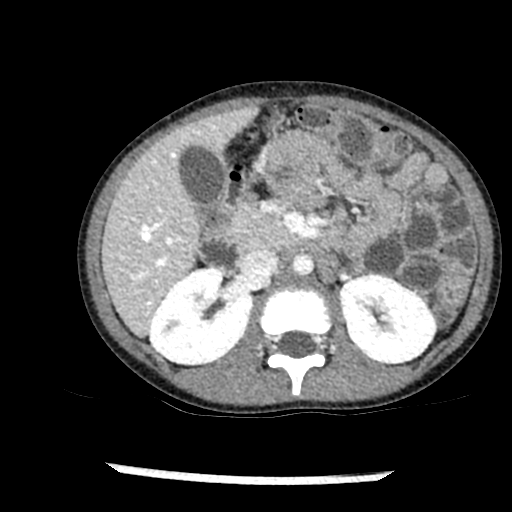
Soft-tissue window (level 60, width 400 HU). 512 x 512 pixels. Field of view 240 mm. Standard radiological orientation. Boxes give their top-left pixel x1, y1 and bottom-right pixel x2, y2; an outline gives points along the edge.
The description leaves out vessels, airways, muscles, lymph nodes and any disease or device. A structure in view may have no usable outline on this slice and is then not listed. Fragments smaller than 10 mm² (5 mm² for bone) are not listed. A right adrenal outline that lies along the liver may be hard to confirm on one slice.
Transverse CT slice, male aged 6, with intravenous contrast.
On this slice:
The liver is at outline [243, 107, 253, 107, 254, 114, 217, 152, 194, 141, 184, 144, 176, 154, 178, 184, 199, 217, 197, 255, 193, 265, 157, 304, 146, 335, 138, 337, 119, 315, 104, 279, 102, 244, 112, 202, 134, 164, 158, 138, 198, 118]. Right kidney: outline [204, 268, 220, 271, 222, 278, 213, 300, 202, 314, 203, 318, 210, 320, 241, 294, 247, 293, 252, 297, 248, 322, 239, 340, 219, 358, 193, 365, 176, 363, 151, 345, 150, 325, 161, 302, 175, 284, 189, 273]. Gallbladder at outline [189, 144, 198, 144, 210, 149, 221, 160, 225, 168, 226, 181, 223, 193, 215, 203, 207, 207, 200, 207, 190, 200, 178, 177, 177, 156, 180, 150]. Large intestine: outline [216, 204, 218, 204, 226, 212, 232, 212, 229, 224, 229, 233, 212, 233, 202, 237, 200, 234, 201, 218, 197, 208, 206, 209]; outline [266, 102, 273, 109, 274, 114, 271, 121, 255, 143, 252, 145, 243, 145, 239, 143, 236, 139, 236, 134, 245, 124, 252, 119]; outline [306, 103, 349, 110, 404, 130, 412, 136, 413, 147, 403, 160, 389, 167, 371, 168, 358, 165, 339, 151, 328, 134, 305, 127, 296, 120, 295, 108]; outline [472, 226, 477, 240, 477, 260, 469, 291, 453, 321, 443, 329, 436, 331, 437, 321, 432, 312, 432, 307, 436, 301, 437, 287, 445, 275, 447, 266, 446, 262, 436, 254, 436, 249, 443, 240, 453, 238]. The duodenum is at outline [213, 235, 230, 236, 244, 251, 236, 272, 231, 277, 226, 277, 224, 273, 217, 267, 206, 265, 199, 256, 200, 241, 207, 236]; outline [237, 160, 241, 160, 244, 162, 246, 166, 245, 187, 239, 204, 234, 210, 229, 211, 224, 209, 220, 204, 224, 197, 227, 187, 229, 167, 234, 161]. The pancreas is at outline [241, 204, 248, 204, 260, 212, 280, 220, 285, 228, 300, 238, 300, 241, 290, 247, 263, 248, 246, 251, 234, 239, 230, 231, 233, 216]. Small intestine at outline [284, 128, 324, 134, 346, 160, 366, 169, 393, 168, 416, 151, 423, 151, 435, 162, 445, 165, 449, 182, 469, 206, 472, 222, 459, 233, 441, 239, 435, 247, 434, 254, 445, 264, 445, 269, 435, 286, 433, 303, 389, 276, 346, 273, 312, 256, 308, 244, 337, 219, 269, 201, 260, 194, 255, 183, 256, 156, 266, 142]. The spinal canal is at outline [291, 330, 300, 330, 305, 332, 315, 343, 314, 351, 300, 358, 295, 358, 286, 353, 281, 353, 278, 349, 280, 339, 285, 332]. Left kidney at outline [362, 275, 389, 278, 424, 300, 434, 318, 435, 332, 419, 355, 400, 363, 384, 363, 366, 355, 352, 341, 339, 296, 346, 282]. Bones: outline [295, 290, 311, 291, 321, 298, 326, 309, 329, 327, 318, 337, 313, 333, 298, 329, 285, 331, 276, 337, 268, 335, 261, 324, 267, 301, 278, 292]; outline [274, 354, 283, 354, 293, 358, 303, 358, 313, 354, 319, 354, 323, 357, 323, 363, 321, 365, 312, 366, 305, 372, 301, 381, 299, 392, 295, 394, 292, 391, 292, 380, 289, 374, 283, 368, 272, 367, 268, 363, 269, 358]. Skin surface: outline [269, 80, 342, 84, 370, 92, 411, 111, 440, 131, 462, 152, 491, 198, 501, 240, 501, 274, 492, 313, 470, 350, 444, 375, 409, 397, 363, 409, 249, 414, 211, 411, 174, 399, 143, 380, 110, 349, 90, 318, 78, 275, 78, 236, 90, 196, 109, 164, 145, 129, 189, 102, 230, 86].